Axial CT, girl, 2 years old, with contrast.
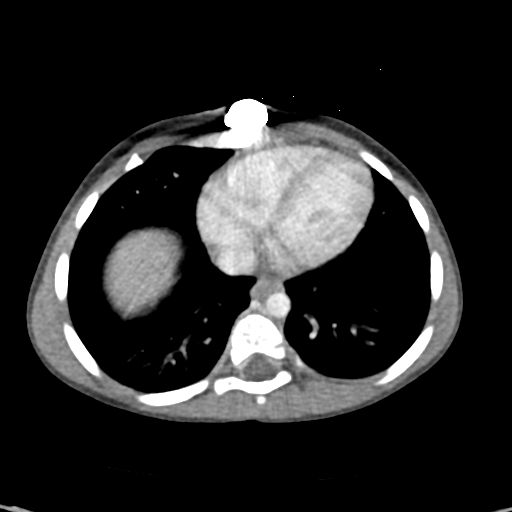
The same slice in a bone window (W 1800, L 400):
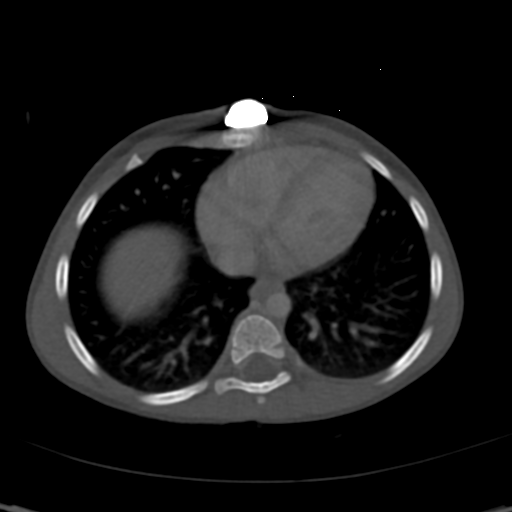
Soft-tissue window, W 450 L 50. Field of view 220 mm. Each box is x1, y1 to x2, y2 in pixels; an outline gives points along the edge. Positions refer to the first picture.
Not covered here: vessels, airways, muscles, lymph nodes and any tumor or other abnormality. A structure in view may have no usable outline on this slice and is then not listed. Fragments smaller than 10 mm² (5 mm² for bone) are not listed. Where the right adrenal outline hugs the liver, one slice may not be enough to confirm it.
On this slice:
Right lung at outline [171, 146, 230, 151, 199, 189, 193, 226, 199, 248, 216, 269, 230, 277, 251, 277, 253, 282, 248, 290, 247, 306, 235, 317, 221, 353, 206, 374, 173, 389, 142, 390, 111, 376, 80, 338, 68, 302, 70, 258, 84, 224, 105, 192, 155, 152] with a hole [153, 223, 169, 225, 186, 238, 190, 250, 184, 276, 155, 315, 125, 324, 110, 311, 99, 288, 101, 263, 113, 241, 125, 231] with a hole [187, 335, 191, 337, 183, 355, 175, 350]; area 43.0 cm². The liver is at outline [146, 228, 164, 229, 177, 238, 180, 246, 179, 270, 173, 286, 159, 302, 138, 315, 124, 317, 116, 311, 105, 292, 104, 269, 110, 251, 122, 238]; area 9.8 cm². Heart at outline [290, 144, 334, 148, 352, 154, 365, 165, 372, 195, 361, 226, 341, 251, 293, 275, 228, 274, 213, 261, 200, 235, 196, 216, 200, 193, 211, 175, 224, 164]; area 34.1 cm². Vertebral canal at x1=242 y1=355 x2=277 y2=380. Esophagus: x1=257 y1=276 x2=275 y2=298. Left lung at outline [375, 172, 389, 182, 407, 203, 423, 235, 429, 258, 427, 312, 410, 345, 388, 365, 364, 375, 337, 374, 306, 361, 288, 340, 285, 328, 294, 301, 287, 283, 329, 268, 352, 247, 366, 227, 376, 201] with a hole [309, 309, 315, 311, 322, 327, 322, 336, 328, 345, 325, 355, 318, 340, 312, 342, 307, 338, 309, 326, 301, 314] with a hole [332, 321, 338, 323, 338, 341, 331, 335, 329, 324] with a hole [350, 321, 380, 327, 382, 331, 378, 334, 362, 333, 379, 344, 368, 348, 355, 340, 347, 330]; area 30.2 cm². Bone at x1=54 y1=253 x2=68 y2=300; outline [65, 324, 68, 325, 74, 331, 95, 362, 99, 372, 98, 375, 95, 375, 86, 369, 71, 350, 64, 333]; x1=75 y1=191 x2=97 y2=228; x1=125 y1=154 x2=142 y2=170; outline [204, 380, 207, 381, 207, 385, 203, 390, 194, 394, 186, 400, 174, 404, 150, 405, 139, 399, 139, 397, 143, 395, 178, 390]; outline [281, 371, 288, 373, 290, 379, 287, 382, 267, 393, 249, 393, 241, 389, 228, 389, 218, 394, 214, 389, 214, 384, 219, 379, 234, 377, 244, 381, 262, 382, 273, 379]; x1=225 y1=131 x2=253 y2=146; x1=230 y1=314 x2=284 y2=366; outline [361, 152, 366, 152, 379, 160, 388, 169, 392, 178, 390, 179, 386, 177, 370, 165, 362, 157, 360, 154]; outline [430, 326, 432, 328, 431, 336, 424, 349, 417, 358, 393, 379, 385, 383, 378, 383, 387, 374, 390, 367, 411, 347, 423, 331]; x1=409 y1=196 x2=429 y2=231; x1=431 y1=252 x2=443 y2=299. The body surface (skin) is at outline [240, 101, 256, 102, 279, 115, 319, 114, 346, 122, 376, 140, 412, 174, 437, 213, 459, 271, 461, 316, 449, 346, 427, 370, 391, 394, 353, 411, 306, 421, 170, 421, 109, 405, 66, 384, 42, 362, 27, 326, 27, 302, 32, 280, 62, 212, 98, 161, 131, 134, 162, 120, 212, 112].